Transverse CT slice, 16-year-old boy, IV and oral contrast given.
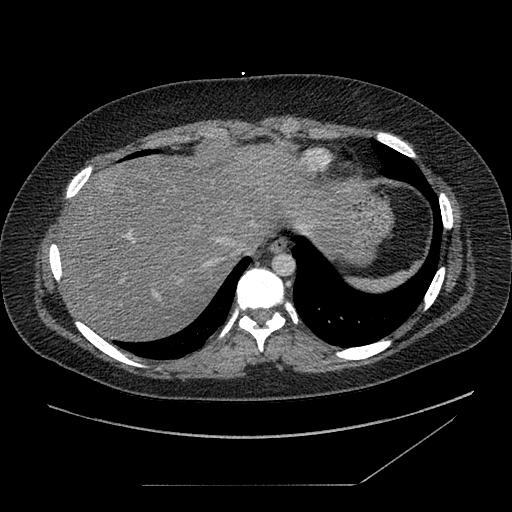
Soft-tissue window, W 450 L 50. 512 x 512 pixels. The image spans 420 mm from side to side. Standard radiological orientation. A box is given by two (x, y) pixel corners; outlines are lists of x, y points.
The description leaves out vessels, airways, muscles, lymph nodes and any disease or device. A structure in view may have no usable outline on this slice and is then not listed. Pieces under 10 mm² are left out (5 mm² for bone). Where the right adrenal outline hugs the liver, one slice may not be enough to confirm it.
Structures:
- Vertebral canal: (253, 308)-(268, 323)
- Right lung: outline (244, 258) (247, 258) (249, 263) (237, 280) (227, 315) (200, 347) (181, 357) (154, 359) (137, 355) (120, 345) (123, 342) (152, 342) (184, 329) (202, 313) (232, 270)
- Left lung: outline (374, 141) (413, 161) (435, 194) (441, 217) (439, 255) (437, 267) (422, 298) (402, 323) (376, 341) (342, 347) (318, 336) (296, 309) (293, 292) (298, 267) (292, 254) (296, 239) (304, 238) (349, 287) (375, 295) (386, 294) (412, 278) (424, 264) (432, 244) (434, 212) (430, 202) (412, 184) (384, 174) (372, 146)
- Heart: (300, 147)-(330, 173)
- Esophagus: (271, 239)-(285, 252)
- Liver: outline (216, 137) (234, 145) (290, 143) (296, 147) (298, 170) (312, 183) (322, 185) (353, 177) (364, 186) (365, 193) (343, 213) (332, 259) (327, 258) (303, 233) (281, 228) (243, 256) (204, 309) (177, 331) (142, 341) (111, 339) (99, 334) (75, 311) (62, 284) (63, 264) (56, 229) (66, 208) (85, 183) (107, 166) (149, 155) (192, 156) (197, 152) (197, 142)
- Spleen: outline (418, 261) (419, 263) (417, 267) (406, 280) (396, 287) (384, 292) (372, 293) (362, 291) (345, 279) (349, 276) (359, 276) (367, 279) (380, 278) (396, 272)
- Stomach: outline (373, 192) (381, 193) (387, 201) (392, 213) (392, 223) (386, 235) (377, 244) (373, 261) (366, 266) (351, 265) (346, 263) (340, 255) (340, 234) (354, 206) (363, 197)
- Bone: (49, 245)-(61, 278); outline (86, 168) (90, 168) (91, 170) (87, 179) (75, 194) (69, 197) (67, 195) (67, 191) (70, 183) (80, 172); outline (78, 322) (89, 328) (95, 334) (115, 348) (124, 357) (137, 365) (125, 363) (102, 351) (79, 330) (76, 324); outline (235, 313) (236, 315) (231, 326) (227, 331) (223, 333) (225, 327) (232, 319); (237, 269)-(283, 308); outline (276, 313) (283, 318) (284, 322) (280, 327) (272, 331) (265, 338) (263, 341) (263, 348) (260, 350) (256, 339) (247, 330) (240, 326) (240, 320) (244, 316) (246, 316) (255, 323) (253, 326) (255, 329) (264, 329) (267, 327) (267, 322); (286, 304)-(297, 321); outline (383, 341) (388, 342) (388, 345) (384, 349) (362, 359) (347, 359) (338, 355) (340, 352) (349, 348) (366, 346); outline (380, 133) (388, 134) (397, 138) (407, 145) (413, 154) (408, 155) (403, 153) (381, 141) (378, 138) (378, 135); outline (440, 269) (443, 269) (443, 280) (434, 300) (429, 306) (426, 306) (425, 295) (434, 277); (440, 194)-(452, 227)
- Body surface (skin): outline (263, 74) (327, 74) (394, 90) (440, 116) (477, 151) (499, 187) (510, 220) (510, 291) (493, 329) (463, 353) (382, 385) (340, 395) (269, 403) (207, 403) (138, 397) (68, 371) (31, 349) (12, 324) (2, 296) (0, 239) (1, 227) (18, 191) (47, 150) (79, 119) (123, 96) (173, 82) (258, 77)